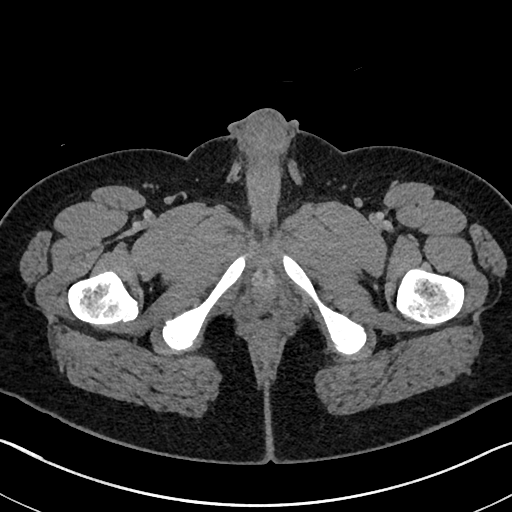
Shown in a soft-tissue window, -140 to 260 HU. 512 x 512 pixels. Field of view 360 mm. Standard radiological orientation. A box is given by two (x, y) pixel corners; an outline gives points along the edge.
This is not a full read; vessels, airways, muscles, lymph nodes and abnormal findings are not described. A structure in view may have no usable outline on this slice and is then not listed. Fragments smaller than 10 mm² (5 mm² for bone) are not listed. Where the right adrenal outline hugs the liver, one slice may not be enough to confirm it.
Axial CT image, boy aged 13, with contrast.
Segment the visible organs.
Upper right femur at outline (108, 270) (113, 271) (119, 277) (129, 294) (137, 300) (139, 306) (137, 318) (130, 322) (118, 321) (112, 324) (91, 324) (78, 319) (72, 314) (67, 302) (69, 287) (76, 281). The upper left femur is at outline (411, 268) (448, 276) (462, 284) (465, 290) (463, 305) (453, 318) (443, 323) (425, 324) (405, 316) (397, 309) (396, 295) (399, 284) (405, 273). Remaining bones at outline (238, 258) (242, 258) (244, 261) (243, 269) (236, 280) (219, 296) (209, 309) (191, 344) (184, 349) (175, 349) (171, 347) (162, 334) (166, 323) (201, 305) (208, 298) (228, 268); outline (286, 256) (300, 267) (311, 283) (317, 299) (323, 305) (332, 311) (341, 314) (363, 329) (365, 333) (365, 341) (357, 351) (353, 353) (343, 353) (337, 349) (330, 336) (328, 327) (318, 304) (288, 275) (284, 267) (284, 257). Body surface (skin): outline (263, 109) (280, 113) (343, 150) (397, 146) (446, 160) (479, 176) (510, 200) (511, 397) (430, 435) (381, 451) (319, 463) (268, 463) (243, 467) (180, 461) (126, 449) (86, 435) (0, 394) (1, 215) (35, 183) (68, 166) (103, 154) (136, 148) (185, 154) (221, 135) (238, 120).